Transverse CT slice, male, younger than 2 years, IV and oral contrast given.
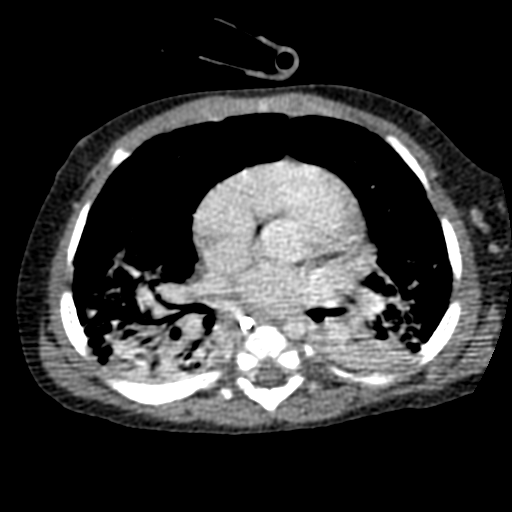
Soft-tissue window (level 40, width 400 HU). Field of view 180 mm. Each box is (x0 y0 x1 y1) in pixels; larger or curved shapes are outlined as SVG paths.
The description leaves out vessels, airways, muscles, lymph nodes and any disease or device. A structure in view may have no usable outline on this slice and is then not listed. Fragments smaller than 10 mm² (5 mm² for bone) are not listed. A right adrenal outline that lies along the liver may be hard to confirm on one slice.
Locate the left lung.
Outline M304 116L349 122L375 134L399 156L421 185L441 229L451 270L447 305L427 337L422 335L423 324L412 311L414 300L404 295L402 288L379 263L378 246L370 234L360 202L349 185L329 168L282 151L283 118Z.
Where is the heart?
Outline M277 161L310 164L336 176L357 203L371 250L365 271L343 295L283 314L255 309L226 292L204 265L193 236L194 215L212 188L241 170Z.
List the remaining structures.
Right lung: outline M250 114L281 116L280 157L247 165L215 183L204 194L191 215V240L196 260L189 276L181 281L164 280L158 270L129 267L128 271L136 282L135 313L130 319L111 317L107 328L100 334L101 342L97 346L91 345L74 301L75 259L90 210L109 177L142 144L156 136Z
Esophagus: (233 311 259 332)
Spinal canal: (257 360 282 384)
Bones: outline M65 293L70 294L78 322L86 338L84 346V355L81 354L72 344L63 325L60 312V303L62 296Z; outline M87 204L88 209L85 216L83 227L75 250L69 262L68 248L72 234L80 212Z; outline M208 372H218L219 374L207 386L198 388L179 399L159 404L142 403L131 399L116 389L111 382L120 381L129 385L163 384L177 381L181 377L179 374L182 373L187 376H195Z; (114 150 127 162); (221 389 231 398); outline M260 326H271L283 336L286 345L279 352L280 354L291 350L296 352L299 362L294 368H288L282 365L278 362L276 356L272 357L270 355H266L259 359L256 365L248 370H243L240 368L237 362V356L241 352L247 354L251 353L246 348L245 343L248 337Z; outline M295 375H298L302 378L301 382L272 410L266 409L259 402L252 399L237 382V380L241 377L248 380L254 388H265L270 390L272 388L282 387L286 385L289 379Z; (336 370 351 377); (354 374 391 384); outline M389 137L394 138L408 151L415 160L424 174L427 186L391 143L388 139Z; outline M454 303L458 304L460 313L450 337L431 359L422 363L421 361L423 355L420 352L422 350V346L430 339L448 309Z; (442 219 461 277)
Skin surface: outline M296 84L352 86L418 110L472 161L498 179L511 240L509 287L497 339L472 390L437 405L397 409L335 425L235 435L127 427L67 409L45 393L34 380L22 351L16 319V288L22 257L36 216L56 173L75 145L118 115L161 98L209 90Z